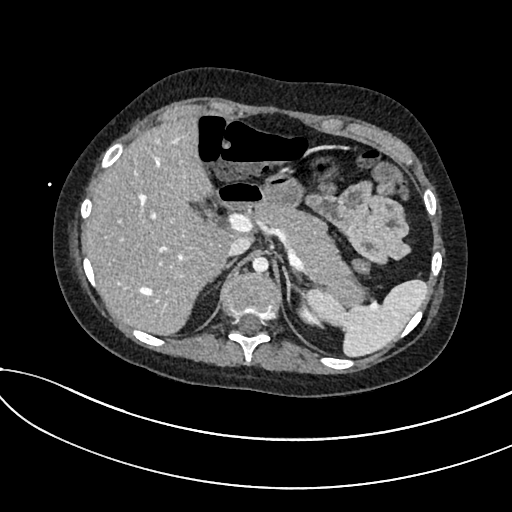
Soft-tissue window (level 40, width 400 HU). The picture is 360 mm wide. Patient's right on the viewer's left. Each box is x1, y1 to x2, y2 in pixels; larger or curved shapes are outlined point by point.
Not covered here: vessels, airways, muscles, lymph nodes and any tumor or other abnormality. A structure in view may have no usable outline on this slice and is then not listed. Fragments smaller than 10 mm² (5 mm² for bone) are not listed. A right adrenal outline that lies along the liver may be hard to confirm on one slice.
CT, axial slice, boy, 12 years old, contrast given.
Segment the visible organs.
Liver: outline [191, 115, 197, 117, 197, 156, 214, 193, 203, 199, 191, 200, 189, 205, 210, 226, 251, 233, 254, 238, 240, 236, 230, 244, 224, 262, 202, 286, 184, 326, 171, 335, 159, 335, 132, 327, 107, 309, 97, 289, 95, 273, 86, 251, 88, 219, 99, 179, 127, 147, 146, 130]; about 106.4 cm² on this slice
Large intestine: outline [200, 115, 225, 116, 267, 132, 304, 136, 309, 144, 297, 161, 283, 163, 258, 178, 225, 181, 215, 186, 197, 150]; x1=351 y1=257 x2=371 y2=275; outline [367, 149, 375, 149, 382, 152, 403, 171, 410, 192, 410, 198, 408, 200, 402, 199, 397, 194, 394, 182, 392, 180, 379, 183, 372, 178, 368, 169, 360, 168, 355, 164, 357, 155]; about 34.0 cm² on this slice
Right adrenal gland: outline [235, 257, 237, 257, 237, 259, 229, 269, 222, 271, 212, 282, 210, 282, 210, 280, 216, 273]; x1=216 y1=275 x2=225 y2=289; about 1.1 cm² on this slice
Duodenum: x1=216 y1=182 x2=264 y2=210; about 5.6 cm² on this slice
Gallbladder: x1=219 y1=216 x2=229 y2=227
Spinal canal: x1=238 y1=313 x2=260 y2=334
Pancreas: outline [265, 201, 281, 207, 295, 208, 322, 219, 347, 265, 359, 282, 369, 289, 369, 297, 361, 304, 346, 308, 332, 293, 319, 288, 296, 251, 287, 242, 286, 234, 254, 215]; about 22.7 cm² on this slice
Stomach: x1=264 y1=173 x2=304 y2=205; x1=309 y1=155 x2=340 y2=181; about 8.7 cm² on this slice
Left adrenal gland: outline [283, 265, 286, 268, 290, 282, 304, 290, 300, 293, 295, 293, 293, 290, 290, 291, 290, 302, 294, 314, 287, 305, 286, 278, 282, 269]; about 1.5 cm² on this slice
Left kidney: outline [300, 299, 304, 301, 320, 319, 325, 327, 311, 327, 300, 320, 296, 313, 296, 305]; about 2.3 cm² on this slice
Small intestine: outline [363, 179, 372, 181, 372, 194, 379, 184, 393, 184, 395, 199, 403, 206, 409, 226, 408, 234, 401, 240, 410, 245, 411, 251, 403, 259, 388, 258, 381, 265, 361, 255, 339, 230, 305, 202, 306, 197, 322, 182, 334, 182, 341, 193]; about 28.0 cm² on this slice
Spleen: outline [413, 279, 420, 279, 427, 286, 427, 293, 421, 305, 390, 342, 372, 353, 358, 357, 345, 355, 342, 349, 342, 330, 323, 321, 306, 300, 306, 292, 315, 289, 330, 293, 346, 310, 352, 306, 379, 305, 393, 287]; about 23.6 cm² on this slice
Skeleton: x1=82 y1=200 x2=91 y2=217; x1=84 y1=260 x2=93 y2=282; x1=103 y1=145 x2=121 y2=166; outline [137, 330, 153, 336, 160, 340, 161, 343, 159, 345, 151, 345, 141, 341, 134, 334, 134, 332]; outline [231, 334, 239, 334, 246, 338, 252, 338, 264, 334, 269, 338, 266, 341, 257, 344, 251, 351, 250, 358, 247, 359, 242, 345, 239, 342, 231, 339]; x1=261 y1=312 x2=271 y2=317; x1=322 y1=358 x2=351 y2=369; x1=403 y1=312 x2=421 y2=334; x1=424 y1=191 x2=435 y2=213; x1=432 y1=253 x2=441 y2=273
Outer skin contour: outline [204, 67, 241, 70, 286, 82, 333, 82, 367, 88, 393, 99, 421, 124, 455, 192, 467, 242, 465, 287, 457, 321, 441, 352, 424, 368, 373, 391, 317, 399, 298, 399, 244, 388, 189, 385, 126, 363, 106, 350, 77, 321, 60, 288, 52, 249, 54, 216, 62, 186, 92, 139, 137, 96, 171, 74]